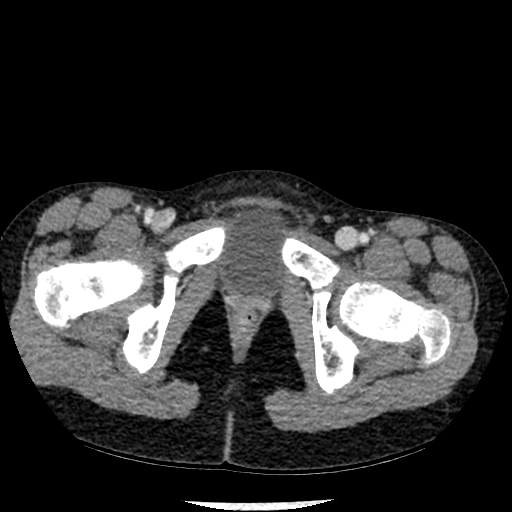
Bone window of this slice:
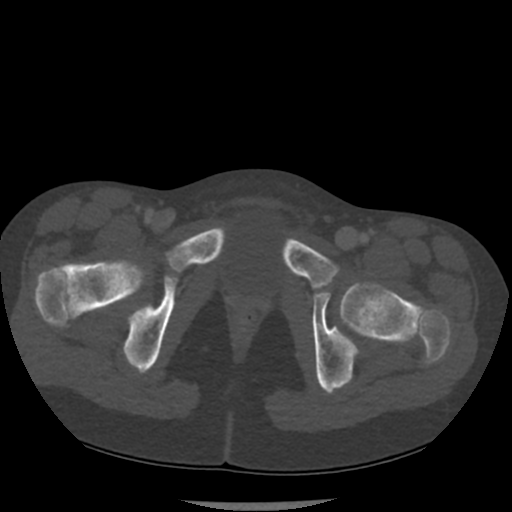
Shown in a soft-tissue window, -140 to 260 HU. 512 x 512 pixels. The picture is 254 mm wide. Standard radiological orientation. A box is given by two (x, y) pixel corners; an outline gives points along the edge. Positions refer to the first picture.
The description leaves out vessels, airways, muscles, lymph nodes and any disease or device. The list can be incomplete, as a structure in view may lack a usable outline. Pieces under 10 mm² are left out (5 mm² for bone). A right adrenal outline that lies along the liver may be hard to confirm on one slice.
Axial CT, girl, 8 years old, with intravenous contrast.
Anatomy:
Right proximal femur at outline (122, 258) (135, 262) (142, 269) (144, 280) (138, 290) (78, 315) (67, 329) (56, 329) (45, 323) (34, 295) (36, 278) (40, 272) (63, 264); 12.7 cm². Urinary bladder: outline (253, 210) (273, 213) (287, 226) (280, 247) (282, 282) (276, 293) (228, 288) (224, 287) (220, 280) (222, 258) (234, 220); 11.1 cm². The rectum is at (232, 309)-(257, 347); 1.9 cm². Left proximal femur: outline (359, 282) (377, 283) (409, 302) (443, 313) (449, 322) (450, 335) (442, 356) (435, 362) (424, 363) (422, 357) (425, 347) (417, 335) (399, 343) (366, 337) (351, 330) (340, 316) (340, 302) (348, 288); 12.6 cm². The other bones are at outline (166, 275) (177, 278) (174, 308) (165, 329) (157, 359) (149, 369) (141, 373) (128, 362) (123, 352) (123, 344) (129, 332) (128, 317) (145, 305) (150, 304) (155, 308) (160, 304) (164, 294) (164, 277); (166, 227)-(224, 271); outline (288, 238) (293, 238) (309, 246) (329, 259) (338, 268) (336, 274) (332, 277) (329, 283) (320, 288) (313, 288) (307, 278) (296, 275) (290, 270) (285, 264) (282, 256) (282, 249); outline (321, 291) (327, 291) (330, 294) (326, 305) (325, 318) (327, 326) (331, 328) (335, 325) (352, 341) (358, 350) (353, 360) (351, 379) (341, 387) (335, 388) (331, 393) (328, 393) (320, 386) (315, 372) (315, 350) (311, 320) (313, 296). Skin surface: outline (249, 169) (274, 170) (298, 176) (362, 208) (412, 213) (448, 222) (472, 236) (493, 260) (508, 291) (495, 343) (467, 398) (447, 424) (425, 443) (365, 463) (305, 471) (170, 463) (110, 451) (84, 441) (64, 424) (38, 389) (22, 359) (1, 300) (1, 229) (35, 198) (68, 184) (116, 182) (172, 189) (217, 174).